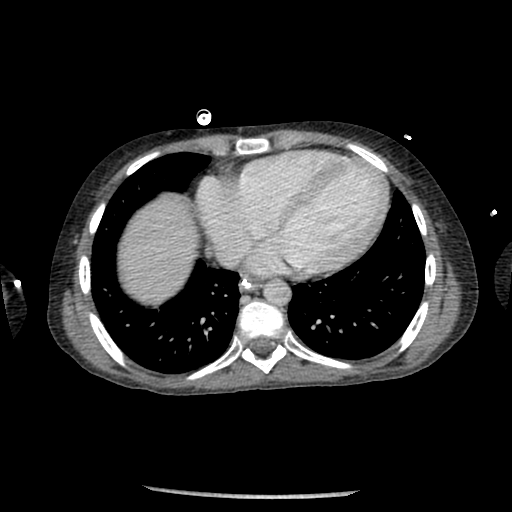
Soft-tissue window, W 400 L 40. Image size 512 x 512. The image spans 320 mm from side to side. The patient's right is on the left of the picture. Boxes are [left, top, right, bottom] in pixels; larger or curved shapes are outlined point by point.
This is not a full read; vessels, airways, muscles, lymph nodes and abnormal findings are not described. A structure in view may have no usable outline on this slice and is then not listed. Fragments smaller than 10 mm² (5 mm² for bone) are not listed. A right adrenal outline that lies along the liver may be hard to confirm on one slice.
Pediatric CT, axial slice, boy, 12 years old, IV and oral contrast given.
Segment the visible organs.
- Right lung: outline 179,152 201,154 208,158 208,163 181,191 161,190 131,213 115,244 118,287 138,307 159,311 185,288 196,264 201,261 207,268 235,272 239,297 231,337 221,354 187,371 164,373 132,359 106,328 92,295 92,247 106,207 120,185 145,164 with a hole 209,326 212,329 206,337 202,329
- Liver: outline 164,192 181,194 192,201 201,239 180,288 169,299 151,306 136,300 121,286 117,275 117,249 132,216
- Heart: outline 291,149 324,149 353,154 386,178 389,183 387,207 373,241 349,265 308,282 278,276 259,278 250,272 221,264 206,247 204,230 196,212 195,197 199,184 210,171 221,165
- Esophagus: [239, 275, 261, 293]
- Spinal canal: [253, 336, 272, 353]
- Left lung: outline 396,191 411,209 425,253 423,290 417,308 402,333 378,353 355,359 320,353 307,345 290,324 288,306 293,288 298,284 310,286 325,280 359,260 380,235 with a hole 318,317 322,322 312,330 309,327
- Bones: [79, 257, 89, 293]; [90, 205, 103, 232]; outline 90,314 94,315 98,319 111,340 120,351 123,364 115,360 101,344 91,325; outline 154,153 157,154 131,173 127,173 128,168 136,161; outline 235,337 241,345 241,350 231,362 202,376 192,379 190,378 190,376 196,372 221,358 230,349; [237, 139, 267, 153]; [240, 302, 282, 337]; outline 279,345 283,347 286,352 270,368 267,373 250,361 246,360 242,356 242,352 246,349 249,349 256,360 267,360 272,356 272,353; outline 288,332 290,332 292,337 302,347 307,350 320,356 346,364 348,365 348,367 339,368 330,366 297,355 286,346 287,342 285,340; outline 350,145 362,148 376,156 384,164 386,170 381,170 373,165 354,151 350,147; outline 424,303 427,304 427,312 424,320 412,341 401,350 401,339 416,313; [413, 205, 426, 234]; [425, 255, 435, 284]
- Skin surface: outline 1,270 12,275 17,280 23,291 26,309 22,321 18,324 14,324 10,320 1,298 2,295 7,303 13,320 16,322 22,316 22,306 18,295 18,291 15,285 9,279 1,275; outline 307,120 356,124 401,142 429,172 457,215 475,263 479,295 469,326 441,356 419,371 380,381 167,395 103,379 86,370 56,342 46,315 54,250 78,190 110,153 136,138 164,130; outline 510,245 510,250 504,256 498,271 498,279 501,287 504,290 510,289 510,292 507,295 503,296 496,291 494,285 494,271 498,258 502,252